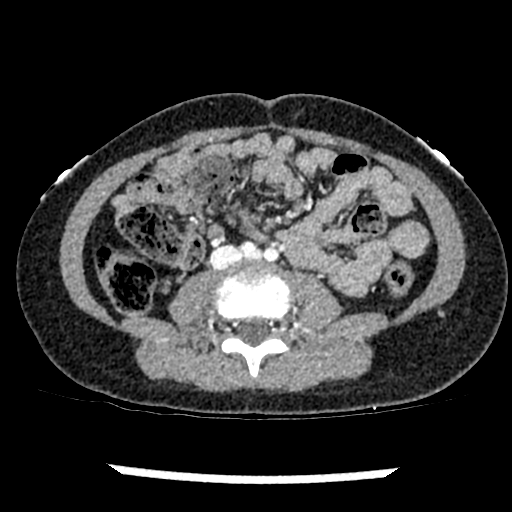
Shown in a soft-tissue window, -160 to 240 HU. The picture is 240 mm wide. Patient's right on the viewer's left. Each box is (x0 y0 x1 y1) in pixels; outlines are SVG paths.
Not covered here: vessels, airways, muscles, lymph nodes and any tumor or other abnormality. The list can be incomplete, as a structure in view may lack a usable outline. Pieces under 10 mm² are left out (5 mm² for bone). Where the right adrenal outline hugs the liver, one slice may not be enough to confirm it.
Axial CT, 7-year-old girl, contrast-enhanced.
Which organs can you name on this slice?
Small intestine and large intestine.
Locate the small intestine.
Outline M266 131L274 141L285 135L293 137L296 152L316 147L354 151L368 158L372 166H385L391 177L406 185L412 194L410 210L401 216L392 215L387 226L410 219L422 223L429 236L424 251L415 259L394 253L377 281L358 298L331 288L321 273L295 269L287 258L286 245L273 235L276 230L293 225L310 212L316 199L330 192L336 181L318 172L310 182L290 163L304 186V192L288 201L278 187L252 180L253 160L249 157L233 162L235 180L217 212L208 208L186 218L199 230L205 244L204 256L194 268L183 271L155 261L135 248L117 230L115 209L110 202L125 192L126 182L135 173L148 169L160 158L182 148L236 140Z.
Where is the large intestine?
Outline M100 242H108L120 250L136 253L155 270L156 284L151 307L146 314L129 316L119 313L104 292L96 273L92 255L93 249Z; (384 258 413 297).
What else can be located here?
Bones: outline M269 275L279 278L288 289V307L281 316L226 317L219 312L217 304L220 296L219 289L228 279L236 277L252 282Z; outline M229 338H236L252 347L258 346L270 339H277L280 340L286 346V348L281 352L266 354L259 362L257 373L253 375L250 372L245 358L240 353L233 351L226 352L223 350L222 344L225 340Z
Skin surface: outline M223 93L261 97L318 94L345 100L390 120L432 146L453 165L491 218L510 264V298L497 331L481 357L461 377L431 396L394 406L320 415L236 416L121 401L76 383L49 359L23 313L16 282L22 236L42 196L68 168L143 119L186 100Z